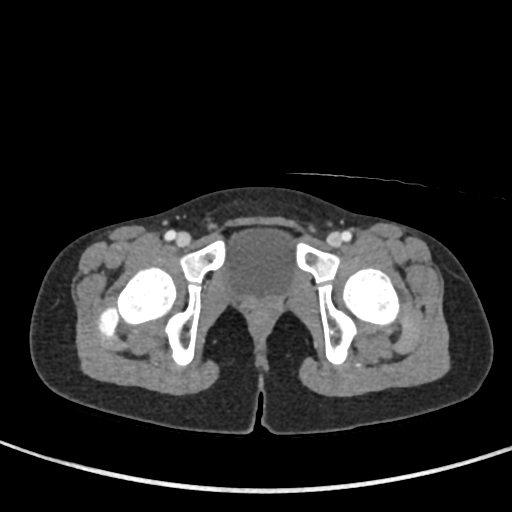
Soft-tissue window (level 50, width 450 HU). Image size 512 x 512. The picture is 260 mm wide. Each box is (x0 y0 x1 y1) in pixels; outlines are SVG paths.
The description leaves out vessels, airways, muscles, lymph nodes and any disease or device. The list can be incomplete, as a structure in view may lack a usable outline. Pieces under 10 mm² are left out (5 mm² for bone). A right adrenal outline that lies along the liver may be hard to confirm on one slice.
CT, axial slice, 5-year-old female, with contrast.
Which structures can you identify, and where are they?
Urinary bladder at outline M254 229L278 230L289 234L293 239L296 275L292 287L282 297H238L228 288L226 272L229 241L239 232Z. The rectum is at (249 310 271 333). Uterus and cervix: (248 299 270 308). The right proximal femur is at (99 307 117 336); (118 268 175 323). Left proximal femur: (343 269 398 323). The other bones are at outline M218 240L223 242L224 245V260L217 269L205 272L199 283H193L200 287V311L194 353L188 363L180 365L172 356V348L165 331L169 320L177 313L184 312L189 303L188 286L191 282L186 278L180 261L185 256Z; (297 243 339 283); outline M328 284L331 286L330 298L333 306L345 314L353 322L356 329V332L347 348L345 359L339 364L332 363L326 357L325 353V338L318 288Z. Skin surface: outline M241 187L299 190L354 212L415 228L444 245L470 279L491 332L492 360L477 391L458 403L420 416L339 434L306 437H282L264 430L239 436L176 432L91 409L52 391L34 367L29 334L38 290L56 256L72 241L98 228L155 214L204 194Z.